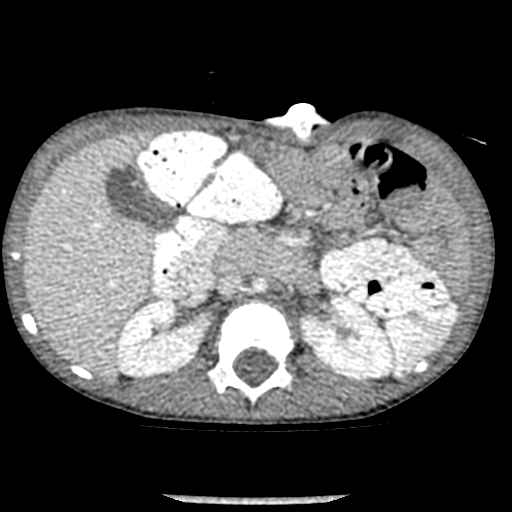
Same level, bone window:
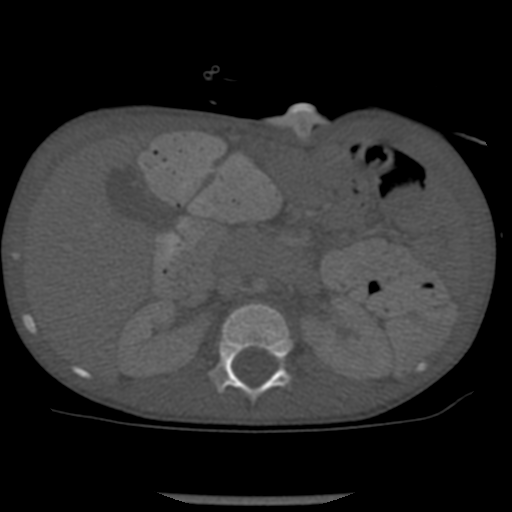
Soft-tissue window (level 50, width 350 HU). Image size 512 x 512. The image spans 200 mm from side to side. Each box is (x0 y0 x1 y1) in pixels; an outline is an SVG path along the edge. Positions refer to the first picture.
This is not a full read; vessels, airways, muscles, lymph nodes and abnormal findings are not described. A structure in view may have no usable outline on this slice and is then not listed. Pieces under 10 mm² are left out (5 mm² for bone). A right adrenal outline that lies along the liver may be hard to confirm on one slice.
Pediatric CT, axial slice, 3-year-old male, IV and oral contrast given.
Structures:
Spinal canal: (234 346 274 385)
Liver: outline M152 130L151 137L130 162H112L101 178L102 196L107 206L118 217L150 231L147 296L125 318L117 332L114 363L119 376L116 384L109 385L87 369L61 357L42 335L24 289L25 231L44 184L73 151L108 136Z
Gallbladder: outline M114 164H126L137 171L147 188L174 213L176 220L173 225L164 230L154 229L126 219L110 207L104 195L103 179L107 170Z
Duodenum: outline M248 230L267 238L311 265L319 277L318 292L313 296H306L278 279L254 274H233L218 269L216 259L220 249L233 236Z
Small intestine: outline M232 130H242L298 148L363 134H378L403 142L424 155L455 194L467 222L471 272L462 303L429 263L405 244L387 237L400 233L396 227L377 220L362 231L319 245L311 261L294 251L312 237L311 229H290L276 235L261 229V224L283 214L287 201L268 171L230 139Z
Large intestine: outline M174 129L203 130L227 141L269 175L283 198V205L274 217L241 223L233 228L213 259L211 296L196 308H185L171 296L153 297L150 294L154 233L169 231L177 224L178 215L146 183L136 157L156 135Z; outline M371 236L395 242L425 263L444 283L461 311L441 350L420 361L403 380L397 381L392 377L395 357L382 322L345 293L327 290L320 279L319 262L326 251Z
Right kidney: outline M165 298H170L175 307L169 329L184 326L199 314L205 315L211 321L194 356L173 371L144 377L124 374L116 362L118 338L124 324L145 305Z
Left kidney: outline M335 295H344L352 300L378 324L387 340L393 364L388 374L364 379L337 373L326 367L303 339L299 317L311 313L325 322L330 315L331 298Z
Bones: (22 314 36 333); (72 366 91 378); outline M244 305H267L275 309L283 317L292 341V347L283 361L284 368L291 377L289 383L283 387L273 386L253 401L242 390L231 385H227L219 392L208 374L220 361L218 344L222 325L235 309Z with a hole M251 345L266 349L280 363L272 375L257 388H250L232 369L236 355Z; (418 363 425 370)
Skin surface: outline M123 106L167 107L247 118L269 116L295 106H308L333 115L382 110L435 131L452 146L471 172L483 195L493 227L495 257L491 290L483 317L468 348L441 377L403 403L372 417L339 423L210 425L161 421L108 407L66 386L48 372L27 348L1 296L4 287L0 241L5 223H1V219L28 161L52 133L84 114Z